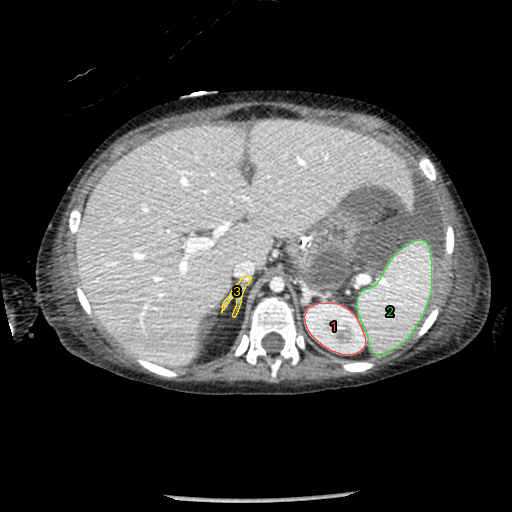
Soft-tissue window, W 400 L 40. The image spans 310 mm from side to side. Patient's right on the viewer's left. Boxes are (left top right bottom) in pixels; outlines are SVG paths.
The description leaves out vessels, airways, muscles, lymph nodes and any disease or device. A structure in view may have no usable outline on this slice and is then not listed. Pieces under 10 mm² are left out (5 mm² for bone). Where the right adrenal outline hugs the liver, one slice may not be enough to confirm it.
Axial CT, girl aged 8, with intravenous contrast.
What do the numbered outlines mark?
1: left kidney
2: spleen
3: right adrenal gland
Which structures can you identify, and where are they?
The liver is at outline M264 120L341 128L368 136L391 148L409 166L413 211L386 185L368 183L355 188L302 233L276 238L263 265L246 259L234 265L227 292L199 320L195 350L189 363L165 365L134 356L101 322L78 268V235L96 186L112 166L145 142L169 132L216 125L238 126L243 130L245 146L239 164L250 182L255 170L249 155L250 134L254 124Z. The right adrenal gland is at outline M247 276H250L251 279L245 286L236 315L234 317L232 316L233 310L236 305V298L234 296L221 312L223 301L229 295L232 288L241 278Z. The spinal canal is at (259 332 285 353). Stomach: outline M339 209H353L359 215L361 231L354 245L346 250L334 248L322 249L314 253L308 259L306 269L304 271L301 270L292 262L288 254V243L300 237L332 212Z. Left adrenal gland at outline M298 274L313 291L319 292L331 298L324 299L319 296H312L307 304L300 306L302 288L298 278Z. The left kidney is at (304 302 365 354). Spleen at outline M415 240H423L429 247V299L409 337L397 347L375 354L370 349L358 315V296L362 290L378 281L399 250Z. The bones are at (70 211 79 232); (77 288 90 313); (139 360 175 376); outline M270 298H276L278 301L286 304L291 311L296 334L295 337L301 336L303 338V347H301L297 341L294 342L298 355L295 363L292 362L293 358L291 356L285 357L282 355L281 351L285 345V340L283 336L275 330L267 332L261 338L260 344L265 354H258L255 357L254 363L249 362L246 358L250 349L249 341L246 349L241 354L236 355V350L242 337L244 335L248 338L250 337L252 320L256 308L261 302Z; (272 360 280 375); (344 362 371 372); (419 310 437 334); (420 159 435 179); (446 227 453 253). Skin surface at outline M242 90H298L352 98L377 106L408 126L445 169L481 242L491 281L490 325L460 350L428 365L364 385L291 395H206L165 389L122 377L83 360L69 351L45 323H38L26 334L15 333L1 298V278L32 274L46 228L72 179L91 154L122 125L150 108L194 92Z.